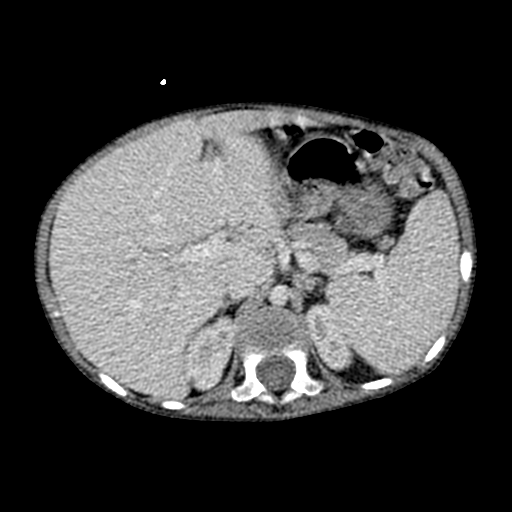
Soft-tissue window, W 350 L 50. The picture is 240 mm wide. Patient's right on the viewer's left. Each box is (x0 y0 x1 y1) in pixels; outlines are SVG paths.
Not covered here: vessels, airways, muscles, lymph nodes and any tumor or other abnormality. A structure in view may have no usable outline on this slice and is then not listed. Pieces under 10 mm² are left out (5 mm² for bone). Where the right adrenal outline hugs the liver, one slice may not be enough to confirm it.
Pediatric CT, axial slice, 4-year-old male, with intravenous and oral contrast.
Anatomy:
| Organ or tissue | Where |
|---|---|
| Liver | outline M242 109L294 113L326 126L284 122L250 131L267 146L287 195L285 234L275 238V271L256 293L228 301L188 338L183 348L181 369L190 390L184 398L143 393L117 382L96 367L72 340L49 271L50 244L58 207L67 189L81 174L123 146L179 122Z |
| Right kidney | outline M223 316H228L233 325L231 354L220 380L212 388L199 391L187 381L183 372V356L186 344L200 328Z |
| Vertebral canal | outline M274 356H283L288 358L292 361L294 365V375L291 381L285 387L276 390L270 389L265 386L257 376V371L260 364Z |
| Large bowel | (277 123 306 140); outline M360 127L375 130L415 149L417 156L428 165L435 179L433 189L420 194L413 200L399 197L396 194L399 184H389L382 169L378 168L374 171L364 156L346 139L344 135L346 131Z |
| Stomach | outline M309 136H331L348 144L382 186L391 202L392 214L386 230L380 235L361 241L341 232L330 213L306 220L294 213L283 164L288 153Z |
| Pancreas | outline M296 222H326L330 224L335 232L346 241L347 251L345 258L340 263L334 265H322L318 261L313 251L312 243L308 238L297 239L290 234L288 226L289 224Z |
| Left kidney | outline M316 304L327 306L337 316L343 338L352 354L351 363L345 369L337 371L327 365L319 356L317 347L310 337L306 315L308 310Z |
| Spleen | outline M439 189L444 190L449 198L458 233L455 305L447 326L422 359L406 371L390 373L365 361L350 346L342 321L328 299L326 286L339 277L358 275L371 278L375 270H383L390 252L405 231L414 203L421 196Z |
| Bone | (100 374 125 395); (163 401 182 408); outline M250 354H258L262 356L255 365L254 369L255 376L264 389L256 396L245 400H238L232 396V391H234L238 386H242L246 380V370L244 363L247 359V356Z; outline M293 350H299L304 354L305 372L307 376L313 380H317L320 382L321 389L316 395L302 392L293 398L287 400L285 399L288 394L296 393V391L291 386L296 374V365L295 362L286 353Z; (363 379 390 389); (425 337 444 360); (460 252 471 279) |
| Body surface (skin) | outline M248 101L318 106L405 128L433 143L454 166L473 217L475 279L465 318L453 343L438 365L422 378L377 399L294 419L198 421L153 414L121 401L87 378L59 345L42 310L34 279L36 231L42 211L57 186L92 152L134 126L188 108Z |